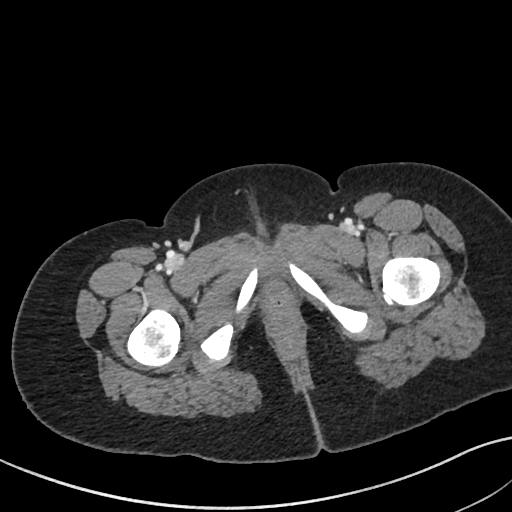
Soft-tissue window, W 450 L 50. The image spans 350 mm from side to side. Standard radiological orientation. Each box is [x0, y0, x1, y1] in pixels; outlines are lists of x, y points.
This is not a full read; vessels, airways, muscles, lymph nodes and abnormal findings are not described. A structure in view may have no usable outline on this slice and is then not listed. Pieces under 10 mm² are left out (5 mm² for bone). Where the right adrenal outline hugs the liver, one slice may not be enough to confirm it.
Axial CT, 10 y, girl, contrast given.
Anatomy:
| Label | Position |
|---|---|
| Right proximal femur | [127, 310, 180, 366] |
| Left proximal femur | [382, 258, 439, 305] |
| Other bones | [201, 324, 233, 360]; outline 254,269 256,269 257,271 257,280 255,287 246,304 241,309 238,310 236,308 242,286; outline 290,264 293,264 307,274 332,303 351,310 365,313 367,316 367,321 364,328 359,332 351,332 346,329 320,299 305,290 296,281 290,270 |
| Outer skin contour | outline 386,162 417,162 449,170 475,185 510,214 511,389 489,395 369,447 277,463 212,463 190,456 104,453 64,439 30,411 14,378 12,335 32,278 62,244 85,231 118,220 155,224 193,185 230,168 289,164 334,180 356,166 |